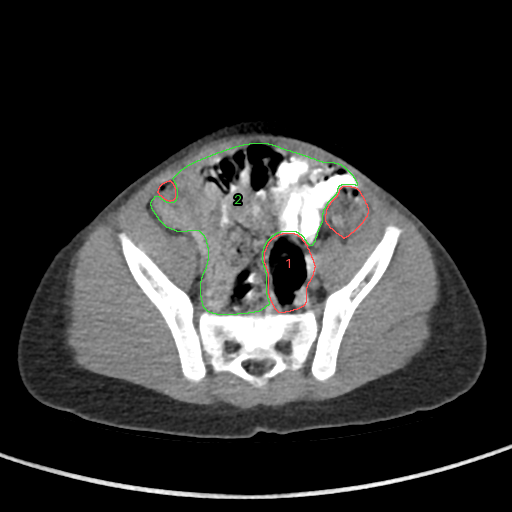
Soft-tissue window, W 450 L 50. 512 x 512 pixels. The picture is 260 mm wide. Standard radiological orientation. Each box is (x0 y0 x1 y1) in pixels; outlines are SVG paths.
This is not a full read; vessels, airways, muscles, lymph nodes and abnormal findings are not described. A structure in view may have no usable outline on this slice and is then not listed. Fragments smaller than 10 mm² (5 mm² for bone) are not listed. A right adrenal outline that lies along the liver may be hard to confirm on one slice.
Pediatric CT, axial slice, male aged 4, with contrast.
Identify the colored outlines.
1: large intestine
2: small intestine
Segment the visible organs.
Small intestine: outline M249 143H268L323 162L341 164L353 175L357 185L342 184L338 187L323 210L322 222L312 245L295 231L278 232L266 242L262 261L268 305L254 312L216 314L203 307L200 296V281L208 259L204 236L198 230L176 231L166 227L152 210L150 202L154 196L173 202L177 189L172 178L187 165Z; 47.7 cm²
Large intestine: (157 180 175 201); outline M282 233H294L302 238L309 249L315 267L306 288L305 304L297 309L278 312L268 294V273L264 263V251L268 242Z; (325 186 368 238); 13.0 cm²
Bones: outline M122 234L188 297L192 306V324L199 340L205 369L204 375L197 381L184 374L169 326L159 309L134 278L123 252L120 236Z; outline M310 311L315 319L316 335L299 367H292L294 339L288 333L271 346L285 364L283 370L264 377L276 364L273 358L266 355L248 357L241 361V367L247 374L260 380V385L255 380L252 382L229 370L215 369L213 356L204 348L200 334V317L204 313L216 316L264 317L267 314L298 315Z with a hole M225 335L234 337L243 345L240 354L225 364L220 356L221 342Z; outline M389 226L400 231L389 262L380 278L355 308L339 344L334 372L320 380L313 374L312 364L322 330L326 301L334 292L351 281L382 240Z
Skin surface: outline M257 120L294 122L325 134L343 147L437 238L459 268L483 318L486 355L476 381L463 394L444 405L397 419L242 439H198L126 430L82 419L36 399L20 377L17 342L30 299L57 251L128 185L187 142L223 126Z